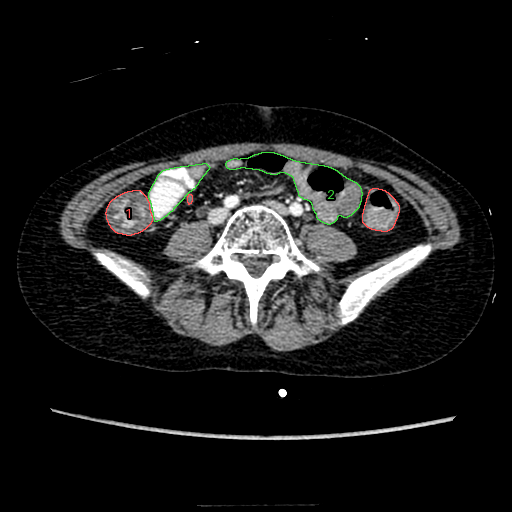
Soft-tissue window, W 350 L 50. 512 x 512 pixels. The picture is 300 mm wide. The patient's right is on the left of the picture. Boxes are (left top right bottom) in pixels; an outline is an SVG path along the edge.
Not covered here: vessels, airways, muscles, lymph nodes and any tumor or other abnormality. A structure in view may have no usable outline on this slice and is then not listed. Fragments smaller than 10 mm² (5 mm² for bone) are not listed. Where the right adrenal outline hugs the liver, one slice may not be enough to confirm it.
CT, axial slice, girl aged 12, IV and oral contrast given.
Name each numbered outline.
1: large intestine
2: small intestine
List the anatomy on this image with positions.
The large intestine is at (105 190 152 235); (187 194 192 204); (362 188 399 231). Small intestine: outline M202 163H206L210 167L195 188L166 216L160 220L154 221L148 192L157 175L165 169Z; outline M261 152H274L296 161L324 165L337 170L360 186L362 195L359 207L351 215L347 217L339 215L334 222L327 224L317 219L311 203L298 195L290 175L284 172L270 174L244 167L229 169L225 165L230 159L247 158Z. Bones: outline M100 254L107 256L118 268L121 269L136 282H140L143 284L147 291L145 293H139L103 264L98 257Z; outline M252 206H263L273 211L285 223L300 253L317 267L302 274L289 269L281 278L271 279L258 300L254 321L250 318V303L244 283L229 277L223 270L210 272L200 264L218 242L228 221L236 212Z with a hole M237 251L257 255L275 253L280 259L260 277L254 278L230 257Z; outline M420 246H427L429 248L424 257L412 267L389 279L371 296L352 319L346 322L343 321L344 315L340 303L346 291L355 280Z. Skin surface: outline M228 102L266 107L307 106L350 116L402 142L469 191L489 224L495 270L483 313L457 347L430 365L385 377L350 379L219 369L158 371L107 361L73 349L36 318L20 290L16 254L22 229L38 197L75 166L131 136L179 114Z.